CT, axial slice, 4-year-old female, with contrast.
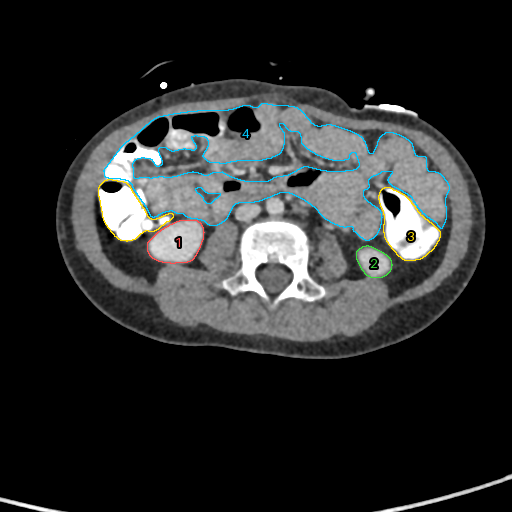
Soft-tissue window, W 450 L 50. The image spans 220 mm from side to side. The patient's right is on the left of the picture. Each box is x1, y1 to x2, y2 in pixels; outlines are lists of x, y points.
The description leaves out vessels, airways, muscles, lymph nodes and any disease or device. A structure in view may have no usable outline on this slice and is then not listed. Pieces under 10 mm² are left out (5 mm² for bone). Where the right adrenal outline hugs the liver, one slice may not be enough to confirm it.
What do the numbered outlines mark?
1: right kidney
2: left kidney
3: large intestine
4: small intestine
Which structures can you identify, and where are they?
- Small intestine: outline [261, 103, 294, 106, 315, 125, 331, 124, 350, 130, 363, 138, 370, 153, 385, 132, 408, 139, 415, 154, 426, 157, 427, 169, 440, 173, 449, 185, 445, 198, 446, 219, 442, 228, 422, 213, 409, 195, 388, 182, 391, 171, 372, 176, 368, 180, 369, 187, 363, 191, 364, 197, 380, 210, 382, 217, 377, 234, 369, 240, 360, 237, 351, 226, 330, 222, 309, 203, 288, 192, 259, 201, 236, 203, 227, 218, 217, 225, 171, 210, 152, 217, 127, 180, 104, 176, 104, 168, 119, 148, 158, 116, 197, 110, 227, 110, 242, 105, 257, 107] with a hole [280, 123, 290, 131, 297, 131, 301, 143, 315, 154, 344, 160, 354, 152, 359, 165, 344, 171, 303, 166, 267, 181, 245, 181, 222, 171, 207, 175, 192, 171, 171, 177, 133, 176, 132, 164, 136, 159, 149, 158, 159, 166, 162, 164, 160, 147, 171, 151, 194, 150, 196, 145, 191, 137, 195, 135, 207, 139, 208, 145, 202, 156, 209, 162, 271, 158, 283, 148, 284, 132] with a hole [198, 187, 207, 193, 220, 194, 207, 203, 196, 191]
- Large intestine: outline [107, 179, 126, 182, 150, 218, 155, 219, 168, 213, 172, 213, 173, 217, 158, 229, 154, 231, 146, 230, 135, 239, 127, 241, 118, 239, 103, 220, 98, 196, 99, 185]; outline [384, 187, 390, 187, 404, 194, 420, 214, 440, 231, 440, 237, 436, 245, 422, 258, 404, 260, 396, 254, 386, 241, 383, 232, 384, 215, 378, 199, 379, 192]
- Right kidney: x1=147 y1=220 x2=204 y2=263
- Left kidney: x1=356 y1=245 x2=392 y2=277
- Skeleton: outline [269, 221, 287, 222, 303, 232, 307, 246, 307, 274, 316, 285, 323, 288, 325, 293, 322, 296, 311, 301, 292, 296, 276, 301, 294, 278, 291, 268, 278, 260, 261, 262, 254, 270, 254, 276, 266, 297, 253, 290, 231, 293, 224, 287, 223, 282, 242, 269, 241, 244, 246, 230, 254, 224]; x1=378 y1=105 x2=404 y2=111
- Outer skin contour: outline [234, 79, 311, 86, 361, 108, 365, 102, 361, 99, 364, 89, 374, 86, 376, 93, 369, 103, 395, 103, 416, 111, 457, 149, 479, 187, 485, 233, 471, 278, 457, 298, 432, 323, 410, 337, 367, 353, 335, 359, 302, 359, 159, 341, 117, 323, 82, 292, 66, 266, 56, 231, 60, 188, 76, 155, 109, 122, 161, 94, 202, 82]